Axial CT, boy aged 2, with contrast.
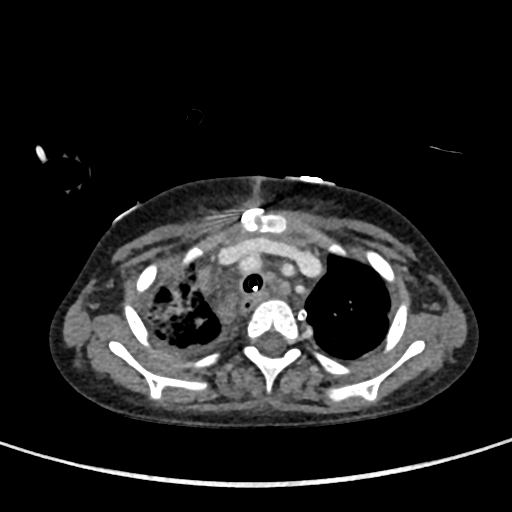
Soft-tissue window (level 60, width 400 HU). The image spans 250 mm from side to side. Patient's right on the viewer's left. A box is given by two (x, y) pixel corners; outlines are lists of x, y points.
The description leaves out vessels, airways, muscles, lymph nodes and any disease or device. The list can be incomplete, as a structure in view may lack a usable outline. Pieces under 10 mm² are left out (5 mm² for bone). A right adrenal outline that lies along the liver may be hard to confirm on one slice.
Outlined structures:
- Right lung: (174, 303)-(220, 347); area 3.4 cm²
- Esophagus: (238, 292)-(270, 315)
- Vertebral canal: (259, 332)-(285, 354)
- Left lung: outline (331, 255) (371, 268) (383, 282) (389, 297) (387, 329) (383, 338) (375, 347) (352, 359) (341, 358) (324, 350) (317, 343) (314, 329) (307, 320) (306, 300) (326, 273); area 15.4 cm²
- Bone: outline (111, 341) (120, 343) (145, 370) (154, 375) (188, 382) (198, 382) (205, 384) (205, 386) (201, 389) (190, 389) (181, 386) (165, 385) (161, 389) (159, 397) (154, 398) (151, 395) (150, 387) (145, 377) (133, 366) (130, 365) (123, 358) (115, 354) (110, 349) (109, 343); outline (126, 306) (129, 306) (141, 320) (146, 331) (147, 345) (143, 344) (132, 331) (125, 313); (137, 266)-(156, 291); (184, 248)-(201, 261); (196, 354)-(216, 366); outline (248, 346) (254, 347) (260, 355) (271, 359) (282, 358) (291, 349) (298, 350) (299, 355) (283, 367) (274, 376) (271, 381) (270, 388) (268, 390) (266, 376) (262, 370) (245, 353) (245, 348); (248, 300)-(297, 339); (316, 354)-(347, 374); outline (418, 340) (421, 340) (424, 343) (423, 349) (420, 352) (409, 357) (390, 372) (379, 383) (376, 395) (373, 399) (366, 399) (358, 394) (349, 395) (338, 400) (330, 396) (332, 390) (373, 379) (387, 371) (400, 359) (406, 350) (415, 341); (367, 252)-(393, 280); outline (403, 305) (406, 309) (405, 326) (398, 341) (390, 349) (387, 349) (387, 337) (391, 325) (396, 313)
- Body surface (skin): outline (224, 176) (278, 176) (291, 182) (344, 186) (377, 198) (400, 212) (441, 257) (473, 311) (477, 345) (467, 368) (446, 389) (414, 409) (351, 423) (289, 429) (210, 429) (153, 423) (107, 411) (81, 395) (62, 376) (54, 362) (50, 350) (50, 327) (60, 303) (94, 247) (112, 223) (149, 198) (187, 182)